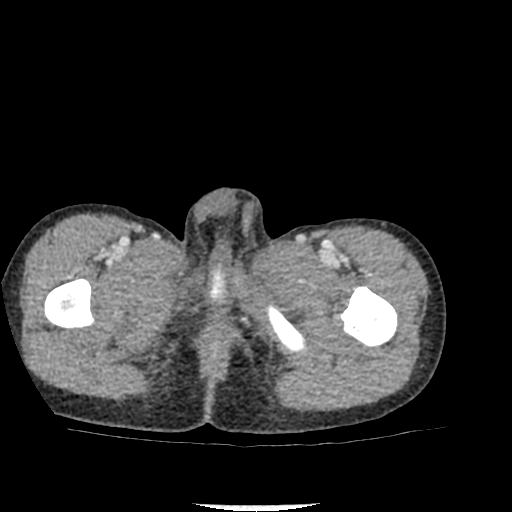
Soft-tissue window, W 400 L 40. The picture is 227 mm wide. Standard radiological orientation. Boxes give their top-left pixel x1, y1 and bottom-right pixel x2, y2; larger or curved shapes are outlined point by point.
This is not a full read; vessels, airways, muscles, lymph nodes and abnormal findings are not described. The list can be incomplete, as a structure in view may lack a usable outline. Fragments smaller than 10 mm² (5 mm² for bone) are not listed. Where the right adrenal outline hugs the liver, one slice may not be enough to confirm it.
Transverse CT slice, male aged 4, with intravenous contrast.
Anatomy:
| Organ or tissue | Where |
|---|---|
| Rectum | x1=209 y1=329 x2=223 y2=358 |
| Gonads (testes) | x1=197 y1=188 x2=233 y2=217; x1=243 y1=201 x2=255 y2=217 |
| Right proximal femur | x1=44 y1=279 x2=93 y2=327 |
| Left proximal femur | x1=341 y1=287 x2=396 y2=345 |
| Other bones | outline [270, 307, 277, 310, 301, 335, 303, 347, 297, 350, 292, 350, 282, 342, 270, 321] |
| Skin surface | outline [221, 188, 236, 188, 249, 193, 259, 204, 267, 224, 277, 231, 333, 220, 369, 218, 395, 224, 423, 245, 441, 281, 446, 316, 439, 361, 418, 394, 397, 409, 370, 421, 289, 435, 254, 435, 210, 428, 179, 433, 117, 429, 70, 419, 49, 404, 23, 360, 1, 303, 4, 298, 1, 273, 26, 234, 52, 212, 88, 203, 117, 206, 175, 227, 201, 197] |